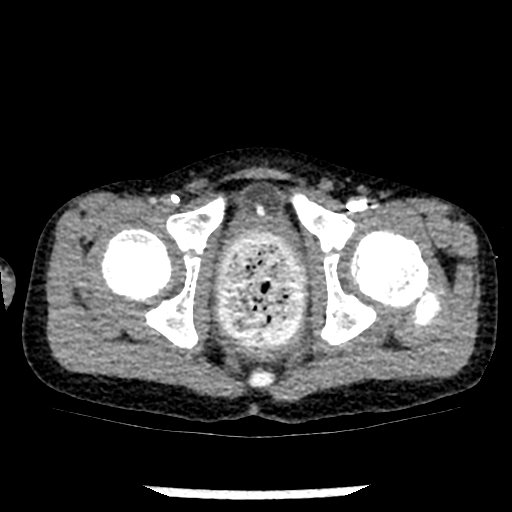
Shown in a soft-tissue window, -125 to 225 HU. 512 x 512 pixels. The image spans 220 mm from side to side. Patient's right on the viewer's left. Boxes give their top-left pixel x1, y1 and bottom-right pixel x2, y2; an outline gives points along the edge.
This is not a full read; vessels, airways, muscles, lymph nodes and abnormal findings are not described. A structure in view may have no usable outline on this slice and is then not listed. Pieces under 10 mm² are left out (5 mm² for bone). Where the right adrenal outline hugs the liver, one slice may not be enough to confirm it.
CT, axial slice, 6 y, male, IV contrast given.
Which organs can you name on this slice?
Bladder, rectum, head of the right femur and head of the left femur.
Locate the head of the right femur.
Outline [129, 229, 144, 230, 155, 236, 162, 243, 170, 263, 168, 280, 149, 297, 133, 298, 119, 294, 108, 283, 102, 270, 104, 254, 110, 241, 118, 233].
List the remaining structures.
- Bladder: x1=236 y1=182 x2=285 y2=221
- Rectum: outline [257, 225, 278, 228, 292, 238, 303, 258, 308, 284, 306, 316, 299, 336, 286, 352, 266, 361, 249, 360, 236, 353, 219, 334, 213, 316, 213, 285, 221, 252, 235, 234]
- Head of the left femur: outline [376, 231, 397, 234, 411, 240, 418, 248, 427, 266, 423, 291, 432, 293, 440, 305, 427, 324, 414, 321, 419, 298, 393, 306, 369, 297, 359, 288, 351, 269, 352, 257, 360, 241]
- Remaining bones: outline [186, 255, 190, 258, 198, 257, 200, 259, 192, 306, 193, 325, 198, 338, 190, 348, 174, 344, 150, 326, 146, 322, 145, 316, 163, 301, 170, 300, 182, 291, 187, 271, 184, 262, 184, 256]; outline [218, 198, 221, 198, 224, 204, 222, 218, 216, 228, 207, 237, 205, 241, 206, 245, 201, 253, 196, 252, 193, 248, 189, 248, 185, 251, 182, 250, 167, 230, 166, 223, 168, 219, 175, 214, 198, 209]; x1=252 y1=374 x2=270 y2=385; outline [300, 194, 331, 212, 345, 215, 353, 222, 353, 231, 340, 249, 332, 247, 329, 251, 325, 252, 321, 248, 319, 238, 309, 231, 301, 222, 293, 203, 294, 196]; outline [333, 254, 339, 255, 336, 273, 342, 291, 346, 295, 354, 296, 361, 303, 370, 307, 376, 314, 375, 319, 365, 329, 340, 344, 331, 344, 321, 336, 321, 331, 326, 324, 328, 298, 324, 259]
- Body surface (skin): outline [257, 146, 301, 152, 411, 186, 458, 206, 477, 221, 489, 241, 497, 268, 497, 328, 487, 362, 475, 381, 462, 391, 438, 401, 391, 413, 354, 414, 309, 423, 278, 423, 259, 418, 197, 423, 76, 399, 50, 387, 34, 372, 24, 351, 23, 319, 18, 300, 12, 293, 1, 291, 1, 284, 7, 282, 1, 267, 14, 276, 20, 276, 27, 270, 42, 231, 54, 213, 73, 198, 99, 186, 158, 176, 214, 154]